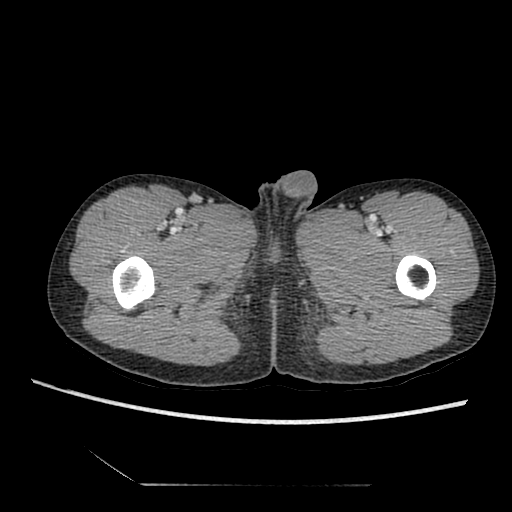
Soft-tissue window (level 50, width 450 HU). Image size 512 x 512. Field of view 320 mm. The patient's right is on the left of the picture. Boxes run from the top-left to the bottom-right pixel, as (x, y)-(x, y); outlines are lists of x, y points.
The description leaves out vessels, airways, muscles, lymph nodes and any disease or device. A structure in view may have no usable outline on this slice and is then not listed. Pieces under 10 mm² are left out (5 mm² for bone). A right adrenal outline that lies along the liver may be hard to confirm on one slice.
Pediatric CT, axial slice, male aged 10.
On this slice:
[{"structure": "gonad (testis)", "location": ["(279, 170)-(317, 198)"], "area": "3.5 cm²"},
{"structure": "left proximal femur", "location": ["(396, 255)-(435, 299)"], "area": "5.4 cm²"},
{"structure": "other bones", "location": ["(112, 256)-(154, 308)"]},
{"structure": "skin surface", "location": ["outline (304, 169) (315, 174) (317, 192) (323, 198) (368, 182) (414, 178) (447, 189) (470, 210) (491, 252) (495, 293) (485, 329) (469, 349) (415, 373) (378, 383) (315, 384) (274, 374) (241, 385) (187, 387) (153, 381) (109, 365) (70, 340) (55, 321) (47, 293) (54, 250) (78, 208) (104, 184) (132, 174) (172, 176) (203, 184) (235, 202) (249, 205) (266, 184)"]}]